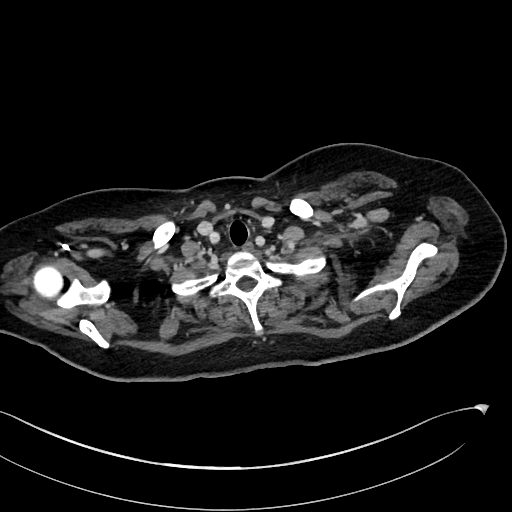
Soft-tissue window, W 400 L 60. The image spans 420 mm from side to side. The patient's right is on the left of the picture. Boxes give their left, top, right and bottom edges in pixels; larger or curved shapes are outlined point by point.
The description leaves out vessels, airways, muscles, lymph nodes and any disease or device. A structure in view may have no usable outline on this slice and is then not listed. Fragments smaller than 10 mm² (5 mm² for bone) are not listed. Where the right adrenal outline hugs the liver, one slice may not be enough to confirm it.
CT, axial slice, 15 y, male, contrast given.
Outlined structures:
- Spinal canal: left=236, top=275, right=255, bottom=291
- Esophagus: left=242, top=242, right=254, bottom=251
- Bones: left=34, top=267, right=61, bottom=296; outline (76, 279) (85, 288) (92, 288) (102, 281) (105, 281) (109, 288) (109, 294) (107, 299) (101, 303) (79, 303) (70, 308) (62, 307) (58, 304) (58, 300) (69, 290) (74, 280); outline (83, 319) (89, 321) (95, 327) (99, 334) (107, 342) (107, 347) (99, 345) (79, 328) (79, 323); left=153, top=222, right=175, bottom=248; outline (214, 274) (216, 274) (216, 278) (213, 282) (208, 285) (205, 285) (191, 294) (180, 295) (176, 293) (172, 288) (174, 284) (181, 284) (188, 280) (202, 279); outline (243, 252) (251, 254) (253, 258) (238, 259) (230, 266) (232, 269) (237, 270) (247, 267) (257, 261) (265, 274) (280, 282) (278, 285) (266, 288) (257, 299) (255, 311) (261, 326) (261, 328) (257, 330) (252, 321) (250, 312) (242, 299) (230, 293) (221, 295) (219, 295) (217, 291) (211, 293) (214, 287) (226, 278) (226, 271) (229, 265) (228, 260) (233, 255) with a hole (243, 274) (250, 275) (258, 281) (257, 285) (249, 292) (243, 292) (235, 285) (238, 278); outline (322, 257) (325, 263) (320, 270) (313, 273) (305, 273) (301, 275) (298, 275) (292, 271) (274, 271) (270, 269) (267, 265) (268, 263) (284, 263) (295, 265) (307, 259) (317, 259); left=290, top=199, right=312, bottom=218; outline (422, 243) (431, 244) (437, 249) (437, 251) (432, 256) (428, 256) (422, 259) (418, 264) (413, 279) (406, 287) (403, 293) (399, 303) (399, 314) (397, 316) (393, 318) (390, 318) (389, 316) (398, 302) (398, 293) (393, 288) (378, 289) (356, 299) (365, 290) (377, 285) (386, 284) (400, 277) (406, 268) (406, 265) (412, 252)
- Skin surface: outline (347, 142) (372, 144) (438, 160) (457, 168) (479, 189) (501, 221) (507, 250) (495, 281) (476, 303) (425, 335) (385, 351) (318, 365) (269, 366) (232, 375) (183, 381) (113, 381) (74, 367) (37, 345) (0, 332) (1, 226) (94, 190) (188, 188) (228, 176) (259, 177) (317, 148)